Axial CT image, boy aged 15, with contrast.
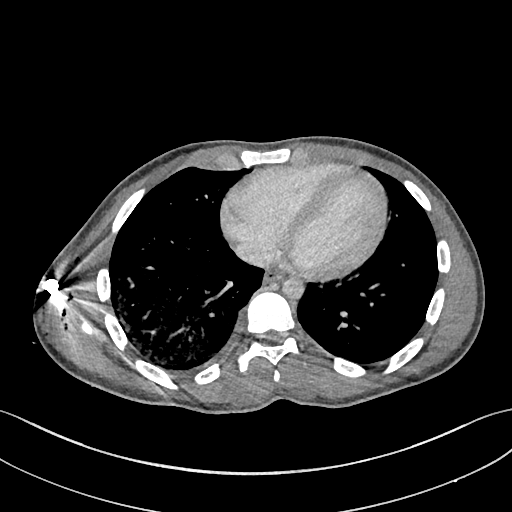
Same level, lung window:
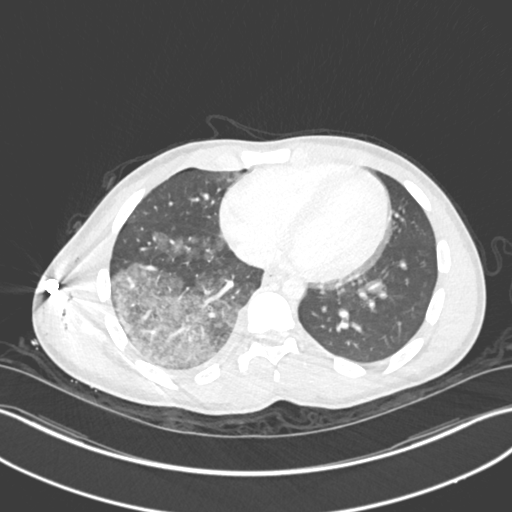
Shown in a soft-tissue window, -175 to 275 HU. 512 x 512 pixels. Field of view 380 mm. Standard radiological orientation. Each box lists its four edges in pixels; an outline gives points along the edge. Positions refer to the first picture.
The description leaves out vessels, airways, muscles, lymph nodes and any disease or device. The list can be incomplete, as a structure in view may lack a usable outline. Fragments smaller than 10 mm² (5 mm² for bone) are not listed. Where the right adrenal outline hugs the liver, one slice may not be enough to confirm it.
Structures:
| Organ or tissue | Where |
|---|---|
| Spinal canal | left=264, top=331, right=278, bottom=344 |
| Right lung | outline (185, 168) (240, 173) (221, 198) (219, 229) (230, 250) (242, 262) (263, 271) (261, 284) (236, 311) (229, 336) (216, 350) (209, 345) (204, 328) (201, 325) (198, 328) (202, 319) (199, 314) (181, 317) (180, 295) (167, 297) (167, 303) (159, 307) (151, 301) (139, 321) (143, 323) (154, 306) (157, 324) (150, 329) (135, 329) (128, 321) (125, 290) (116, 289) (114, 294) (110, 279) (112, 249) (128, 217) (153, 188) with a hole (141, 265) (152, 265) (155, 269) (145, 270) with a hole (127, 275) (136, 281) (136, 290) (129, 290) (123, 285) (127, 282) with a hole (226, 279) (234, 285) (210, 303) (216, 316) (209, 318) (199, 311) (198, 305) (218, 292); about 87.8 cm² on this slice |
| Left lung | outline (375, 170) (399, 182) (423, 209) (435, 236) (437, 280) (423, 322) (415, 334) (388, 357) (360, 363) (325, 349) (298, 320) (298, 304) (309, 284) (322, 289) (327, 284) (337, 288) (357, 278) (384, 240) (392, 210) (386, 189) (372, 172) with a hole (376, 281) (381, 284) (374, 290) (368, 290) with a hole (342, 309) (348, 313) (346, 320) (339, 315) with a hole (342, 319) (348, 322) (348, 326) (338, 330) (337, 325); about 72.6 cm² on this slice |
| Heart | outline (278, 165) (347, 165) (363, 170) (379, 183) (387, 200) (387, 218) (379, 243) (361, 264) (339, 277) (315, 280) (284, 269) (255, 265) (232, 249) (224, 235) (220, 217) (226, 194) (252, 172); about 85.9 cm² on this slice |
| Esophagus | left=263, top=268, right=285, bottom=283; about 1.6 cm² on this slice |
| Skeleton | left=95, top=269, right=110, bottom=301; outline (105, 313) (112, 315) (117, 320) (125, 334) (127, 342) (122, 350) (114, 343) (107, 330) (104, 319) (106, 315); outline (139, 190) (143, 190) (141, 198) (120, 227) (114, 232) (112, 230) (112, 225) (117, 213) (125, 201) (131, 195); outline (138, 360) (147, 362) (162, 370) (167, 374) (171, 382) (176, 386) (176, 388) (171, 389) (165, 387) (147, 378) (135, 367) (135, 363); left=195, top=363, right=219, bottom=384; outline (289, 337) (294, 339) (297, 347) (297, 353) (289, 351) (285, 353) (275, 364) (272, 363) (266, 357) (262, 355) (257, 355) (252, 357) (248, 361) (247, 368) (244, 371) (240, 371) (238, 359) (250, 348) (253, 343) (255, 342) (262, 346) (271, 347) (281, 346); left=241, top=149, right=289, bottom=166; left=248, top=292, right=293, bottom=333; left=274, top=370, right=279, bottom=381; left=334, top=358, right=364, bottom=377; outline (419, 338) (423, 342) (418, 351) (397, 369) (386, 373) (385, 371) (390, 364) (391, 358) (409, 343); outline (406, 181) (410, 181) (415, 184) (424, 193) (430, 203) (430, 209) (428, 210) (423, 207) (412, 195) (404, 183); left=426, top=289, right=444, bottom=324; left=437, top=240, right=450, bottom=272 |
| Outer skin contour | outline (306, 136) (348, 138) (387, 150) (423, 173) (454, 209) (475, 248) (485, 294) (477, 334) (456, 363) (420, 383) (343, 407) (306, 405) (280, 399) (252, 411) (206, 413) (115, 395) (73, 376) (48, 354) (34, 326) (34, 311) (42, 295) (42, 280) (58, 254) (121, 181) (154, 158) (188, 144) (212, 140) (275, 142) |